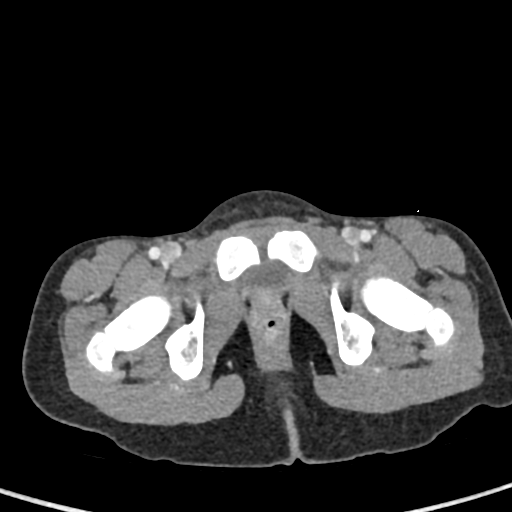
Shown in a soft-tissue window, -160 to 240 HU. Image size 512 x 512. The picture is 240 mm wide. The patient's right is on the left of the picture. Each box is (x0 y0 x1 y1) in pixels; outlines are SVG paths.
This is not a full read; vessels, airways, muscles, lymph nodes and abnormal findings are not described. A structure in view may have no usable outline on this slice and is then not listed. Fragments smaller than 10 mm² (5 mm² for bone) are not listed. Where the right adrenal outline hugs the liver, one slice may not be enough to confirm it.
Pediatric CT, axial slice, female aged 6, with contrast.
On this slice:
Right proximal femur: outline M149 295H160L169 300L171 310L166 324L139 347L115 351L111 358L113 371L101 373L91 364L86 355L90 340L96 332H102L112 320L133 303Z
Urinary bladder: outline M276 260L282 262L290 270L292 274V279L290 281L280 285L265 288L250 287L242 281V274L249 266L257 263Z
Rectum: outline M268 316L280 317L287 322V330L283 347L276 351H264L256 345L255 326L258 321Z
Left proximal femur: outline M372 276H383L394 280L430 303L434 308L445 311L453 322V333L449 340L443 345L437 346L433 337L424 328L404 331L372 314L364 306L360 296L362 285Z
Other bones: outline M198 304L201 306L204 314L202 366L196 376L185 380L171 368L169 354L165 344L175 331L183 325H187L193 321Z; outline M236 236H243L251 240L257 249L259 262L248 266L233 279L224 280L220 276L218 270L216 261L217 252L223 240Z; outline M285 230L300 231L304 233L313 244L316 253L313 257L311 267L307 271H298L279 258L269 257V241L277 232Z; outline M335 285L343 309L348 313L352 312L357 314L366 320L374 329L371 337V351L358 365L347 364L339 355L335 323L330 302L332 289Z
Skin surface: outline M257 190L291 194L344 215L432 217L465 233L484 256L510 305V406L476 409L431 443L411 453L372 455L329 464L298 463L260 470L191 467L145 459L99 435L64 424L44 413L26 389L22 355L38 291L56 259L71 247L99 237L153 236L185 230L224 201Z